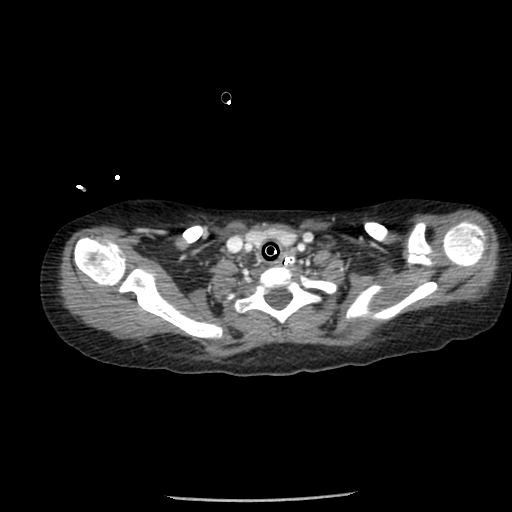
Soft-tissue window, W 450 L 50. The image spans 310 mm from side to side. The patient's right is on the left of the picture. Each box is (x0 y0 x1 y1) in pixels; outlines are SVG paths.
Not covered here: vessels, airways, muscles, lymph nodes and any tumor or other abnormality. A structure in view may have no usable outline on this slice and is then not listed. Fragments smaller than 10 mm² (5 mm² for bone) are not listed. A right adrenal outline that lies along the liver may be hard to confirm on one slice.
Pediatric CT, axial slice, girl, 8 years old, contrast-enhanced.
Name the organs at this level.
Spinal canal and esophagus.
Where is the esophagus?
At (276 254 296 267).
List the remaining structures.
- Spinal canal: (264 286 292 309)
- Skeleton: (74 238 125 285); outline M135 269H141L152 274L159 295L182 315L197 322L213 324L219 327L221 329V335L218 337L194 336L160 316L143 309L137 302V296L133 291L121 292L119 290L121 285Z; (183 226 203 242); outline M275 267L287 269L291 274L288 280L290 282H295L301 289L317 296L319 299L301 306L282 322L271 314L260 309L238 311L235 307L236 301L252 295L256 291L257 287L263 284L260 280L261 275L270 268Z with a hole M286 283L289 284L288 288L292 292L293 298L282 310H276L270 307L263 299L264 289L274 284Z; outline M302 277L308 280H320L331 282L335 285V290L329 293L316 287H306L302 283Z; outline M373 285H377L380 288L370 298L367 304L368 312L363 315L347 317L346 315L348 310L360 294Z; (365 222 386 240); outline M426 282H434L436 284V288L430 294L408 304L397 313L388 318L374 317V315L378 312L394 306L402 301L418 287Z; (408 223 431 264); (444 223 483 265)
- Outer skin contour: outline M145 198L216 208L277 210L344 209L405 198L471 204L491 213L510 232V294L496 321L481 333L431 351L362 365L287 375L238 376L181 373L105 363L68 344L48 320L40 295L42 262L56 233L69 222L112 204Z